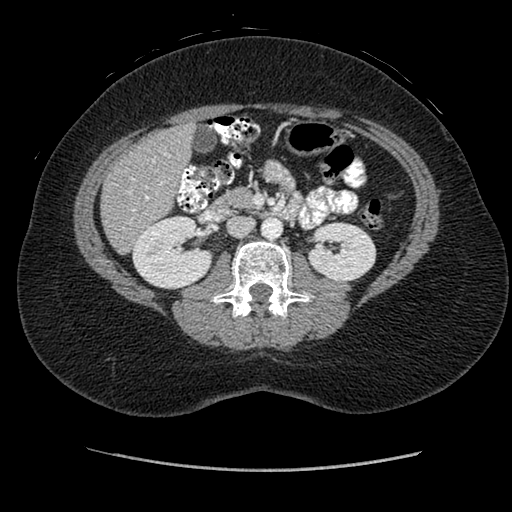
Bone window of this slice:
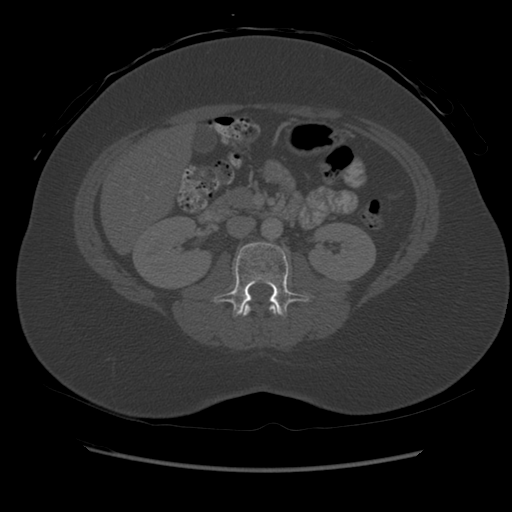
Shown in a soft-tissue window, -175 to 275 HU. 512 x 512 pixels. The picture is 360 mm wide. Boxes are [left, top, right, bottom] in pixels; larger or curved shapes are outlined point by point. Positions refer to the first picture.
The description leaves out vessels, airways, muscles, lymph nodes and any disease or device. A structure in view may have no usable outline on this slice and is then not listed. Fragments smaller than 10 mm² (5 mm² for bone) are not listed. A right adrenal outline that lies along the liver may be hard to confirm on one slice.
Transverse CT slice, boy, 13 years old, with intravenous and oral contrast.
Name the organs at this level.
Liver, right kidney, large intestine, gallbladder, duodenum, pancreas, spinal canal, small intestine, stomach and left kidney.
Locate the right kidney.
Outline 175,216 190,218 195,223 195,231 175,249 179,253 194,249 208,251 211,253 211,262 208,269 195,281 181,287 161,287 150,283 139,274 133,262 133,250 138,238 145,230; about 19.4 cm² on this slice.
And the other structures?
Liver: outline 186,123 193,123 190,156 170,210 146,227 127,253 117,252 101,220 100,195 106,176 120,158 145,139; about 35.4 cm² on this slice
Large intestine: outline 224,114 250,115 260,126 260,133 250,143 250,150 240,167 233,171 232,181 221,185 214,196 207,200 207,205 203,209 197,213 187,213 178,206 176,195 188,166 190,164 208,165 216,159 225,158 231,150 220,141 220,134 206,122 210,118; [318, 143, 355, 185]; [359, 197, 384, 230]; about 26.4 cm² on this slice
Gallbladder: [191, 124, 215, 153]; about 2.9 cm² on this slice
Duodenum: outline 213,202 218,202 224,207 236,210 238,212 220,221 199,223 197,220 197,216; [257, 211, 280, 218]; about 3.4 cm² on this slice
Pancreas: [217, 187, 260, 209]; about 3.1 cm² on this slice
Spinal canal: [249, 283, 271, 300]
Small intestine: outline 266,160 280,162 291,174 295,180 296,188 303,196 319,186 326,186 338,191 345,189 356,194 358,198 357,207 349,214 330,213 317,226 308,230 301,228 296,220 283,219 282,211 290,195 276,183 265,180 262,175 262,165; [342, 157, 367, 188]; about 17.0 cm² on this slice
Stomach: [287, 121, 343, 154]; about 7.5 cm² on this slice
Left kidney: outline 336,222 348,223 360,228 371,239 374,246 375,259 373,264 366,272 353,279 337,280 323,275 312,266 308,258 309,253 314,248 326,248 334,254 340,252 341,244 338,241 332,239 316,241 314,239 314,232 318,228; about 14.0 cm² on this slice
Skeleton: outline 252,242 265,242 287,250 285,258 288,258 287,262 290,266 287,288 296,294 307,295 307,301 290,302 284,316 274,314 269,309 271,304 269,297 273,289 261,280 252,284 248,289 252,298 247,303 250,310 244,316 234,315 231,302 213,300 215,296 233,289 235,283 233,265 237,253 241,247
Outer skin contour: outline 246,34 310,40 372,63 426,104 461,150 501,237 510,265 510,294 499,329 490,345 463,375 441,391 418,402 377,413 343,413 295,397 256,391 184,415 132,417 97,405 67,387 44,366 32,349 18,309 18,261 38,182 64,134 112,82 140,64 196,42